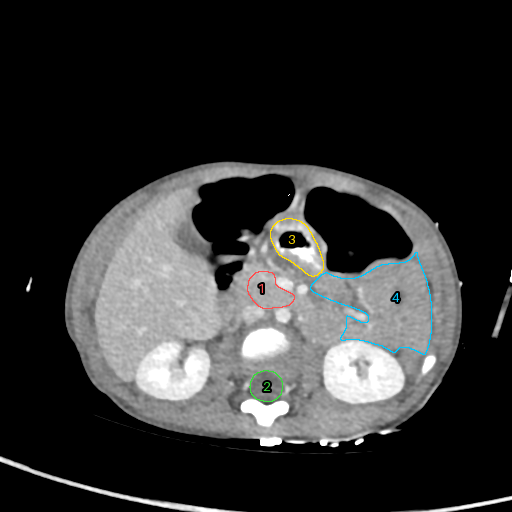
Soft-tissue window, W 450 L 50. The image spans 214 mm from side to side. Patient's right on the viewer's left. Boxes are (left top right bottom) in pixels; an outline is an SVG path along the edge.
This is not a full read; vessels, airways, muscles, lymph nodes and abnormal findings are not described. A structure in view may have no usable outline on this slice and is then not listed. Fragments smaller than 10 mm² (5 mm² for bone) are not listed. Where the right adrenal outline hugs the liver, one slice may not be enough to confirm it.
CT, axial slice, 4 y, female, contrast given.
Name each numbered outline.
1: pancreas
2: spinal canal
3: stomach
4: small intestine
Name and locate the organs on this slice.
Spinal canal at (249 370 282 401). Liver at outline M178 187H190L193 199L171 239L179 248L204 262L213 284L219 333L202 340L169 337L157 342L139 357L132 381L124 382L112 371L98 345L94 328L96 298L108 264L120 243L159 199Z; 24.7 cm². The gallbladder is at outline M185 220H187L193 226L207 244L209 248L205 256L202 257L183 248L174 240L173 238L177 228Z; 1.3 cm². Stomach at (270 218 323 276); 3.6 cm². Pancreas: (247 271 294 308); 2.2 cm². The duodenum is at (218 283 252 333); (293 295 344 347); 5.1 cm². Small intestine: outline M415 252L431 301V333L425 354L408 347L392 352L363 340H341L347 315L361 322H366L368 316L313 292L311 284L325 272L341 278H354L381 264L404 262Z; 12.9 cm². Large intestine at outline M268 172L292 178L297 187L295 198L264 232L256 248L255 268L247 280L236 283L217 298L204 259L211 247L187 218L195 199L194 188L200 182L213 178Z; outline M314 185L345 188L392 213L411 236L415 244L413 253L400 261L379 263L352 277L326 270L322 250L300 213L304 195Z; (397 349 421 379); 26.9 cm². The right kidney is at outline M168 340H176L183 344L180 355L182 359L193 346L201 347L209 356L210 370L204 386L196 394L186 399H160L141 390L135 382V373L142 357L150 349Z; 6.1 cm². The left kidney is at outline M344 341H361L389 352L398 362L405 377L401 390L391 397L366 403H350L332 396L323 383L324 356L332 346Z; 7.3 cm². The bones are at outline M247 399H255L264 405H269L277 401H284L288 404V410L284 414L277 416L269 427L262 426L257 422L253 414L242 411L240 407L241 404Z; (242 328 287 358); (422 355 435 373). The skin surface is at outline M211 163H237L269 170L312 165L344 172L398 193L433 221L449 248L459 277L461 330L455 354L441 382L410 418L379 427L362 437L337 441L325 437L282 440L270 435L211 439L175 433L141 422L120 409L92 382L74 347L65 320L68 279L82 244L98 221L135 190L172 172Z.